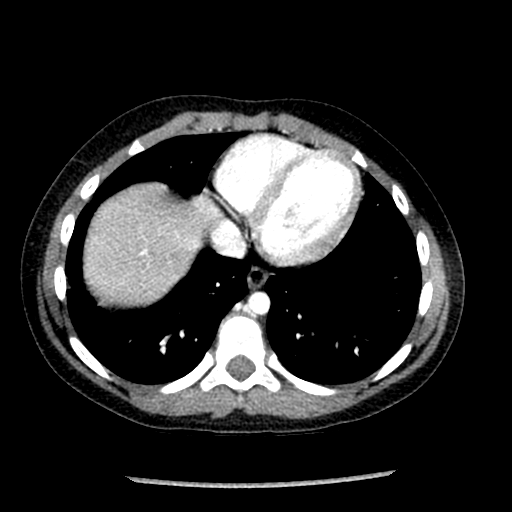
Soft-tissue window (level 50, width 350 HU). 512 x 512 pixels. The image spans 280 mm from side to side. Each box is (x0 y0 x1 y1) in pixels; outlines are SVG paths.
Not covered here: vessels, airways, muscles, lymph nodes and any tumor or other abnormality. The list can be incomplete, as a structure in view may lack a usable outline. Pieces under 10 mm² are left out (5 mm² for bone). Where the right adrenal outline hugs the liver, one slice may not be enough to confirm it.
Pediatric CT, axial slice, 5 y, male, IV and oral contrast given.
Outlined structures:
| Structure | Location |
|---|---|
| Right lung | outline M229 133L236 137L215 159L200 189L183 193L159 179L134 181L102 199L85 228L79 285L97 308L122 322H126L134 312L147 310L165 299L190 273L205 250L241 260L249 266L245 275V294L221 318L209 346L189 371L159 383L132 381L104 364L89 349L72 322L68 295L76 286L66 274V259L76 222L104 182L134 156L178 136Z with a hole M182 327L186 329V336L182 340L175 334L168 342L166 354H159L158 341L166 333Z |
| Liver | outline M140 183L165 184L178 196L213 214L215 223L186 273L163 296L137 307L110 305L97 299L86 284L84 242L100 205L120 190Z |
| Heart | outline M259 132L279 134L334 150L348 158L357 170L361 189L351 223L337 245L314 263L295 267L269 263L257 250L241 215L214 187L212 175L225 152L239 139Z |
| Spinal canal | (227 356 253 379) |
| Esophagus | (247 267 266 288) |
| Left lung | outline M367 176L391 198L415 244L420 282L413 322L395 350L370 373L352 381L333 383L304 379L282 362L270 342L268 314L272 300L266 283L272 276L282 272L292 274L323 260L341 243L364 201Z with a hole M354 331L370 341L351 338L349 336Z with a hole M356 344L360 347L359 358L351 351Z |
| Bones | (54 267 66 298); (60 215 74 243); outline M72 338L78 340L99 363L106 373L107 377L100 375L80 358L72 347L70 342Z; (80 175 98 198); (129 141 143 154); outline M207 353L211 356L213 362L195 381L187 387L176 392L167 393L163 390V388L168 384L190 373L203 360Z; outline M235 316H243L256 324L265 352L263 364L279 383V388L276 391H272L258 383L247 389L232 388L225 383L217 384L207 390L202 388L201 382L217 363L216 351L220 340L221 326Z with a hole M237 354L247 356L256 366V370L241 383L225 370L226 363Z; outline M272 354L275 355L279 364L288 373L306 382L324 387L330 390L331 392L328 394L316 395L300 389L279 370L275 369L268 364Z; (352 151 366 166); outline M405 345H408L410 349L404 359L390 372L376 379V376L385 364Z; (393 186 408 213); (417 233 429 264); (419 282 432 314) |
| Skin surface | outline M186 94L246 100L300 98L331 104L373 127L418 171L439 202L457 241L463 265L464 297L459 325L447 353L432 375L412 394L365 419L313 433L230 436L203 431H160L104 409L73 389L49 366L30 331L20 285L24 240L40 201L69 159L110 121L150 100Z |